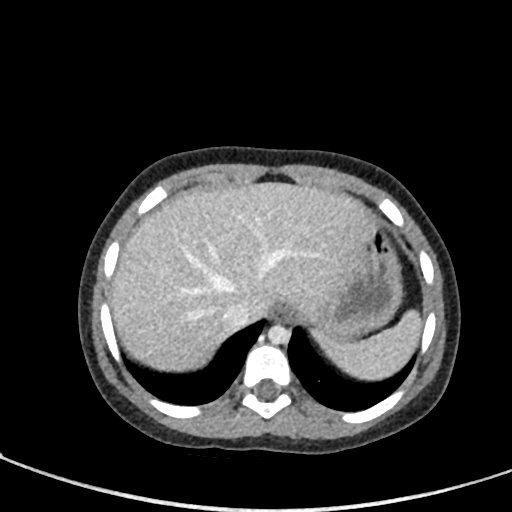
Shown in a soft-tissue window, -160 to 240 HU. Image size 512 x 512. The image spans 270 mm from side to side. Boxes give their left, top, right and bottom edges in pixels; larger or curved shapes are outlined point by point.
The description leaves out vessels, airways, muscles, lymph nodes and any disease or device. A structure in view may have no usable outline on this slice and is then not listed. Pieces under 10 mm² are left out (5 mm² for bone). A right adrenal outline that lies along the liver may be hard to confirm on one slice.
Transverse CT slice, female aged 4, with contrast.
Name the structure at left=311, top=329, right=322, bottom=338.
Pancreas.
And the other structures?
Vertebral canal: left=258, top=379, right=278, bottom=400
Right lung: outline (258, 323) (261, 328) (249, 346) (237, 374) (222, 393) (209, 401) (177, 403) (163, 399) (148, 390) (135, 377) (130, 368) (131, 366) (154, 380) (193, 382) (211, 370) (220, 351) (231, 338)
Left lung: outline (297, 329) (303, 332) (309, 345) (324, 365) (343, 380) (358, 384) (375, 384) (393, 377) (408, 365) (409, 370) (393, 391) (368, 407) (355, 410) (329, 407) (308, 392) (290, 365) (288, 345) (292, 334)
Esophagus: left=269, top=302, right=290, bottom=321
Liver: outline (254, 184) (285, 184) (326, 190) (357, 203) (371, 219) (374, 229) (361, 247) (350, 276) (311, 315) (287, 301) (278, 300) (273, 301) (260, 317) (251, 320) (247, 304) (232, 303) (224, 311) (227, 332) (223, 340) (208, 361) (197, 368) (168, 371) (135, 359) (120, 339) (112, 297) (116, 268) (130, 234) (155, 211) (183, 195)
Spleen: outline (408, 310) (417, 311) (421, 318) (419, 341) (404, 366) (384, 379) (369, 380) (350, 375) (336, 365) (318, 342) (324, 336) (340, 343) (352, 343) (372, 337) (396, 326)
Stomach: outline (379, 227) (388, 237) (399, 260) (402, 280) (399, 306) (391, 319) (375, 331) (350, 341) (334, 339) (316, 325) (313, 318) (354, 274) (365, 244)
Bone: outline (104, 304) (107, 306) (110, 315) (115, 343) (117, 347) (117, 359) (113, 355) (108, 345) (102, 328) (101, 308); left=104, top=243, right=118, bottom=276; outline (158, 187) (160, 187) (165, 192) (165, 197) (146, 211) (140, 213) (139, 207) (141, 203) (151, 192); outline (152, 400) (156, 400) (174, 406) (195, 407) (197, 408) (199, 413) (194, 416) (186, 418) (174, 417) (160, 411) (152, 404); outline (248, 394) (253, 395) (259, 402) (265, 403) (273, 403) (281, 395) (284, 394) (289, 398) (290, 402) (286, 406) (284, 406) (274, 414) (266, 418) (243, 403) (244, 398); left=244, top=346, right=289, bottom=386; outline (398, 392) (401, 392) (401, 395) (398, 400) (389, 409) (370, 420) (353, 423) (346, 421) (343, 418) (346, 414) (354, 414) (367, 410); left=380, top=199, right=402, bottom=225; left=420, top=252, right=433, bottom=282; left=422, top=314, right=435, bottom=350
Body surface (skin): outline (214, 146) (312, 149) (352, 156) (391, 174) (416, 199) (440, 235) (451, 259) (460, 310) (459, 339) (451, 375) (439, 400) (423, 417) (376, 441) (326, 455) (225, 451) (178, 447) (158, 441) (125, 421) (105, 401) (86, 364) (78, 327) (80, 278) (92, 239) (115, 201) (144, 169) (172, 154)